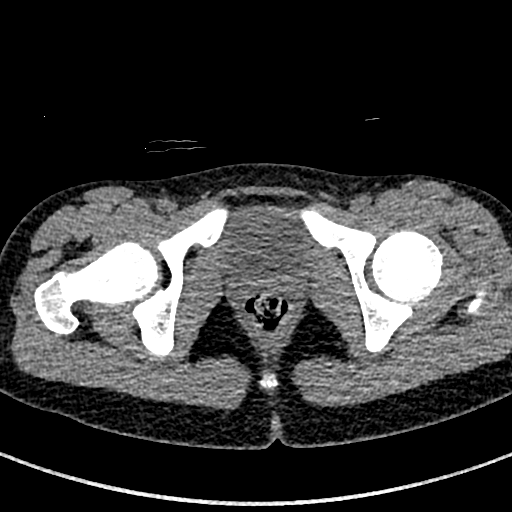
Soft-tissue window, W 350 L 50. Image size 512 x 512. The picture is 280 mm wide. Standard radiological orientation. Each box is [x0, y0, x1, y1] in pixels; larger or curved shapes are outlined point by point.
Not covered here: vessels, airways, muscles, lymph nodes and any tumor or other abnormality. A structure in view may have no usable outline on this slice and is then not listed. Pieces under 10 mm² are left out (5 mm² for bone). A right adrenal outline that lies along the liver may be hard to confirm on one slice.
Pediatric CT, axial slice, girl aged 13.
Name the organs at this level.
Urinary bladder, rectum, right proximal femur and left proximal femur.
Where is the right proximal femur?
Outline 120,243 140,245 152,254 156,264 156,279 148,294 132,302 106,299 75,301 69,306 69,312 79,326 70,331 49,329 33,302 32,295 38,284 60,270 77,270.
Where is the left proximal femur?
Outline 396,231 422,233 433,242 441,255 441,269 437,282 425,297 417,301 400,301 381,290 374,280 372,271 374,253 377,247; outline 482,282 487,282 490,285 488,297 485,303 476,313 468,315 466,313 467,308 475,295 479,285.
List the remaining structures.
- Urinary bladder: outline 254,205 284,207 301,217 309,239 309,247 304,256 291,263 271,267 237,264 220,256 216,242 229,216 240,207
- Rectum: outline 278,285 296,289 301,293 301,298 287,332 279,341 271,344 258,336 249,327 238,309 237,301 243,292 251,288
- Other bones: outline 216,209 226,212 222,230 211,245 204,246 194,242 187,248 181,261 182,287 174,316 173,346 165,355 155,354 143,343 141,329 133,311 137,305 159,290 165,290 171,282 172,273 158,246 160,242 170,239; [262, 380, 276, 386]; outline 305,211 317,212 336,224 367,232 375,238 374,246 363,266 365,282 371,292 390,302 407,304 412,312 378,351 370,351 365,345 366,331 362,309 344,254 337,246 322,245 312,235 302,217
- Outer skin contour: outline 244,163 292,164 357,175 434,176 479,188 510,206 510,397 435,425 369,441 313,448 274,445 257,450 230,450 170,445 109,433 1,395 1,243 32,208 56,192 87,182 151,180